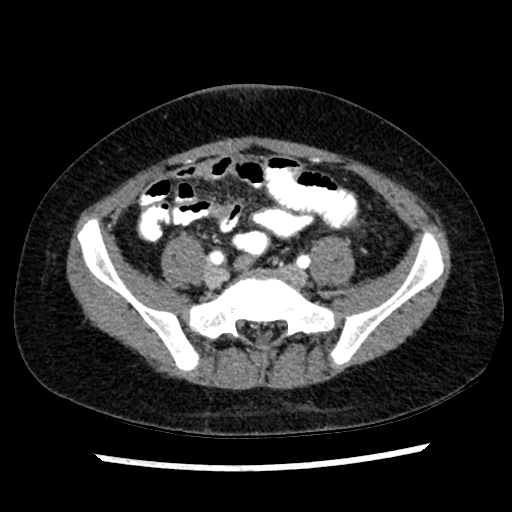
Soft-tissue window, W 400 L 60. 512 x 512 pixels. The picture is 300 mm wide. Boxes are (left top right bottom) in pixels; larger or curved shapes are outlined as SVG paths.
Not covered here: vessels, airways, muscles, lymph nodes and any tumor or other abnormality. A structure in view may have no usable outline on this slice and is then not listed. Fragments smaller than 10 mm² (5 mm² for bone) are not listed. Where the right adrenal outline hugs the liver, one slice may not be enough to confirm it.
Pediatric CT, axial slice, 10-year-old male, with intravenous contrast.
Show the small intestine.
Outline M234 153L290 156L309 170L326 172L342 188L356 194L359 202L357 223L347 229H332L314 214L299 213L277 205L263 189L226 174L214 181L200 179L197 192L201 197L221 204L235 196L243 200V211L231 232H221L214 217H203L186 226H163L159 239L153 242L138 238L136 225L140 208L136 200L150 182L192 162Z; (228 229 270 272).
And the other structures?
- Large intestine: (248 206 315 239)
- Bones: outline M92 219L97 221L111 264L127 290L144 306L172 313L176 317L185 338L198 356L197 363L192 369L179 368L158 333L135 307L90 270L84 259L78 234L84 225Z; outline M248 278L280 280L310 303L330 311L333 314V326L322 331H297L289 334L288 324L284 319H238L235 322L236 336L223 332L211 338L190 325V310L194 306L213 301L229 287Z; outline M426 233L433 236L439 248L443 264L441 273L381 320L346 362L336 363L331 353L340 339L347 317L379 307L403 285L416 260Z
- Skin surface: outline M238 83L300 86L353 102L418 141L464 188L481 218L491 245L501 285L503 313L485 366L460 392L423 411L363 429L291 437L220 439L147 429L92 413L52 394L29 370L14 330V292L26 233L46 192L86 150L132 118L196 90Z